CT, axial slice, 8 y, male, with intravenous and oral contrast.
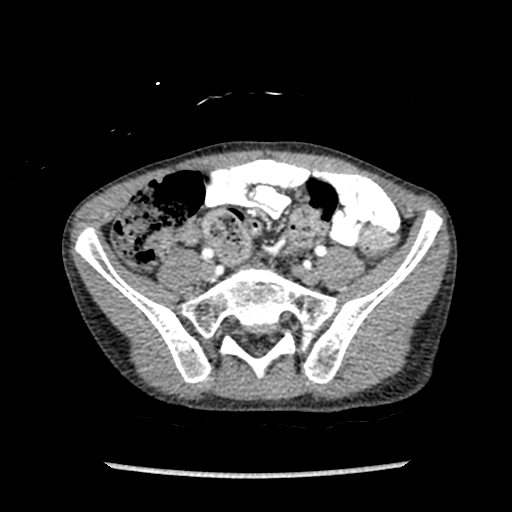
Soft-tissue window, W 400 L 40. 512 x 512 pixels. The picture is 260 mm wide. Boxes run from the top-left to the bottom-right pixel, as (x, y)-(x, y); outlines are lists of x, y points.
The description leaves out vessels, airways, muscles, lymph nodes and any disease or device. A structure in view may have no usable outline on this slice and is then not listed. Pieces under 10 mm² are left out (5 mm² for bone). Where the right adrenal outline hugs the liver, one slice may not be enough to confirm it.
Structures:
Small intestine at outline (255, 160) (270, 160) (315, 172) (364, 176) (390, 199) (400, 217) (399, 227) (393, 230) (365, 221) (360, 225) (353, 245) (332, 239) (330, 229) (340, 206) (340, 195) (328, 180) (312, 173) (300, 187) (281, 190) (293, 201) (276, 220) (247, 206) (229, 202) (210, 206) (206, 203) (211, 170); (260, 238)-(285, 262). Large intestine: outline (184, 168) (200, 169) (204, 173) (203, 204) (206, 207) (234, 206) (261, 222) (263, 233) (251, 240) (250, 255) (237, 267) (226, 264) (212, 247) (183, 245) (171, 248) (149, 272) (128, 267) (119, 260) (110, 244) (116, 217) (140, 187) (164, 173); outline (311, 176) (319, 178) (334, 189) (338, 196) (337, 207) (325, 232) (301, 252) (286, 259) (284, 252) (289, 242) (287, 223) (302, 197) (307, 180); (358, 227)-(399, 259). Skeleton at outline (87, 228) (93, 229) (107, 260) (122, 280) (144, 297) (168, 308) (185, 331) (197, 342) (210, 367) (208, 374) (202, 380) (188, 382) (183, 379) (168, 345) (145, 313) (76, 250) (78, 237); outline (250, 270) (269, 271) (313, 292) (335, 298) (334, 310) (314, 330) (305, 329) (298, 316) (288, 309) (278, 315) (277, 321) (253, 325) (243, 324) (234, 314) (229, 314) (219, 322) (212, 335) (205, 337) (182, 312) (182, 305) (235, 274); outline (287, 333) (291, 335) (293, 340) (293, 344) (295, 347) (293, 352) (281, 353) (271, 359) (264, 367) (263, 374) (260, 377) (257, 375) (253, 367) (246, 360) (236, 354) (222, 353) (220, 350) (224, 338) (228, 336) (248, 355) (257, 359) (261, 358) (265, 356); outline (428, 210) (432, 210) (442, 221) (425, 253) (409, 273) (362, 320) (332, 377) (324, 383) (310, 379) (305, 372) (304, 364) (316, 342) (330, 328) (346, 302) (370, 294) (397, 271) (410, 252). Outer skin contour: outline (247, 140) (307, 142) (344, 152) (428, 190) (446, 207) (457, 240) (454, 293) (433, 370) (426, 383) (411, 396) (388, 405) (332, 413) (196, 410) (147, 395) (124, 378) (100, 350) (76, 307) (63, 264) (62, 238) (73, 210) (92, 192) (129, 172) (212, 144).